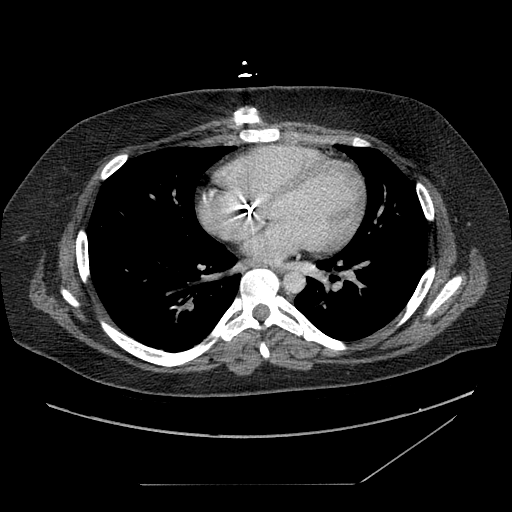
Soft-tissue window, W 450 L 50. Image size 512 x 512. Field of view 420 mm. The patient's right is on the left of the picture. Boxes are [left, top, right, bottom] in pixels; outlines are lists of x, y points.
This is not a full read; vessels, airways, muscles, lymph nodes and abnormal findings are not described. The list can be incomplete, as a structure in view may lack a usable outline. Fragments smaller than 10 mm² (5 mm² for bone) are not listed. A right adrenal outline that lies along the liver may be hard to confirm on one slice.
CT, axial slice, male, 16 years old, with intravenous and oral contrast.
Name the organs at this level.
Right lung, heart, spinal canal, esophagus and left lung.
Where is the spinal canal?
Outline 258,305 263,305 268,309 268,314 264,319 258,319 253,314 254,309.
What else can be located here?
Right lung: outline 213,146 230,146 232,149 203,173 195,188 193,208 201,227 236,260 222,271 202,273 194,283 238,275 239,285 230,305 205,337 187,349 166,351 126,333 102,303 90,274 88,224 103,182 130,159 163,148 with a hole 198,263 206,268 200,271 196,267 with a hole 187,295 194,298 194,308 176,317 175,311 169,307
Heart: outline 262,143 334,148 357,163 364,182 366,205 357,230 344,246 326,257 306,262 240,258 203,228 194,208 196,187 202,175 231,152
Esophagus: [276, 267, 284, 273]
Left lung: outline 341,146 373,148 388,158 413,184 427,226 425,267 407,302 382,327 349,341 332,337 319,329 294,304 295,298 307,285 307,278 322,284 326,293 337,292 346,281 353,283 360,295 361,290 367,287 356,276 356,271 365,268 370,263 369,259 347,268 342,268 344,262 338,259 335,265 339,267 328,271 318,266 319,262 333,257 349,243 362,223 368,203 364,175 358,164 340,149 with a hole 384,186 386,187 385,202 383,201 with a hole 382,202 384,211 374,224 375,213 with a hole 322,300 326,304 325,309 319,304
Bones: [62, 290, 77, 305]; outline 81,232 85,235 87,240 88,272 84,279 80,275 76,258 76,240; outline 123,155 126,157 124,162 105,178 102,177 102,171 104,167 114,158; outline 104,324 144,346 171,354 184,352 208,344 210,345 206,350 188,361 178,365 160,365 142,359 124,349 108,335 103,327; outline 255,269 269,270 279,283 276,294 291,304 323,334 338,341 342,348 331,349 316,341 307,340 303,335 291,332 275,323 267,325 265,321 270,315 270,309 264,303 256,304 251,311 252,317 257,321 257,327 247,327 229,340 216,336 213,333 216,325 234,301 242,296 241,282 244,275; outline 272,128 277,130 279,134 278,137 272,141 247,141 243,139 244,134 251,130 266,130; [260, 344, 269, 357]; [354, 138, 364, 145]; outline 431,269 433,270 434,275 425,295 413,312 402,322 401,320 407,311 408,303 416,290 421,278 427,271; outline 419,184 426,190 433,206 433,216 430,219 424,213 420,199 421,196 417,191 417,186; outline 456,277 459,277 461,279 457,288 451,295 429,314 429,308 446,284
Skin surface: outline 245,86 344,86 396,94 430,106 459,133 497,185 510,222 510,290 499,332 491,345 405,375 350,387 228,397 168,397 135,393 92,381 25,348 16,340 1,290 2,216 18,186 49,146 78,122 125,104 191,90 240,89